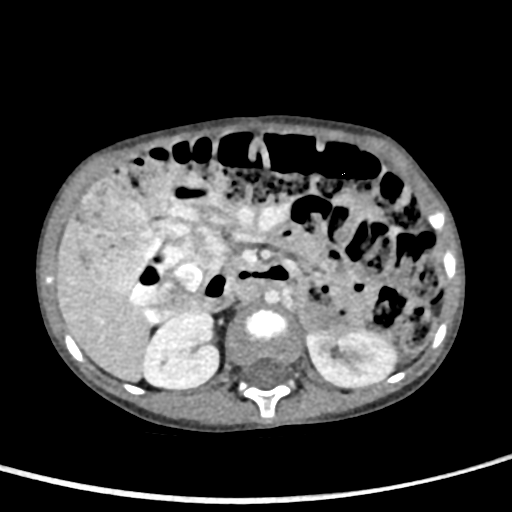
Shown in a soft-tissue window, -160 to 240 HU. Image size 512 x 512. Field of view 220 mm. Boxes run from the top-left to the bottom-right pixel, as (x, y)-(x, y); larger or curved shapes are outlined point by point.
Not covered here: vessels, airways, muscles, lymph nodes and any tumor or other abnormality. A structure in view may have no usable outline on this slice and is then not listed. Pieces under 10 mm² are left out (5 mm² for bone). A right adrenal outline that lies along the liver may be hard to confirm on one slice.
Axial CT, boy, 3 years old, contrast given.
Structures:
Vertebral canal: outline (262, 359) (271, 359) (275, 361) (281, 369) (280, 379) (277, 383) (269, 388) (265, 388) (256, 384) (252, 377) (252, 369) (254, 364)
Liver: outline (72, 216) (79, 258) (89, 281) (101, 292) (133, 305) (148, 324) (149, 335) (141, 360) (141, 376) (137, 381) (116, 377) (100, 367) (77, 342) (64, 321) (57, 295) (56, 274) (60, 242)
Pancreas: (227, 255)-(243, 269)
Duodenum: outline (250, 263) (280, 263) (289, 266) (294, 271) (299, 282) (300, 293) (298, 298) (292, 299) (273, 285) (245, 282) (235, 288) (233, 303) (230, 306) (213, 311) (200, 305) (198, 300) (199, 289) (210, 275) (220, 271) (231, 274)
Small bowel: outline (194, 179) (207, 183) (222, 202) (235, 208) (255, 210) (285, 205) (285, 218) (292, 226) (334, 248) (364, 273) (369, 280) (370, 295) (363, 326) (339, 334) (306, 331) (298, 318) (303, 291) (299, 264) (288, 250) (280, 247) (240, 243) (221, 269) (206, 275) (199, 263) (174, 239) (167, 224) (174, 188) (180, 182); (337, 192)-(376, 215)
Large bowel: outline (237, 129) (302, 131) (358, 142) (397, 170) (416, 191) (437, 238) (444, 297) (434, 311) (436, 326) (432, 336) (407, 362) (400, 363) (396, 344) (389, 335) (366, 327) (372, 286) (362, 269) (334, 246) (291, 223) (284, 202) (257, 208) (235, 206) (222, 200) (201, 178) (177, 182) (170, 192) (165, 211) (169, 235) (203, 273) (196, 290) (196, 308) (180, 311) (154, 327) (137, 305) (101, 289) (90, 279) (79, 249) (77, 208) (91, 184) (112, 166) (145, 149) with a hole (344, 189) (369, 196) (380, 217) (371, 218) (337, 204) (334, 197)
Right kidney: outline (191, 310) (204, 312) (213, 320) (214, 328) (210, 342) (218, 350) (215, 372) (206, 381) (191, 388) (174, 389) (152, 384) (146, 379) (143, 371) (144, 355) (149, 342) (164, 323)
Left kidney: outline (354, 331) (374, 332) (387, 337) (395, 351) (395, 365) (383, 379) (361, 387) (349, 388) (330, 382) (318, 371) (308, 351) (307, 336) (314, 333) (336, 337)
Bone: (66, 336)-(82, 360); (127, 386)-(143, 393); outline (279, 385) (284, 385) (289, 388) (289, 392) (281, 396) (276, 401) (273, 409) (273, 415) (271, 417) (263, 417) (258, 404) (250, 397) (244, 395) (244, 392) (251, 387) (263, 391) (268, 391); outline (260, 310) (271, 311) (279, 315) (285, 322) (284, 328) (281, 331) (274, 333) (269, 337) (257, 337) (251, 333) (247, 327) (248, 319); (391, 374)-(401, 381); (430, 214)-(443, 228); (435, 328)-(443, 345); (444, 252)-(455, 277)
Body surface (skin): outline (283, 115) (335, 120) (380, 132) (405, 149) (438, 189) (453, 216) (465, 268) (461, 320) (447, 354) (432, 375) (406, 397) (378, 411) (341, 421) (208, 433) (157, 425) (121, 409) (91, 389) (71, 370) (56, 350) (44, 325) (36, 291) (35, 261) (42, 224) (54, 196) (85, 158) (120, 140) (211, 120)